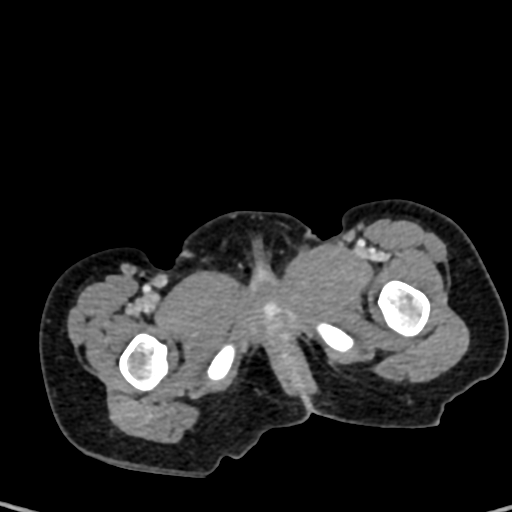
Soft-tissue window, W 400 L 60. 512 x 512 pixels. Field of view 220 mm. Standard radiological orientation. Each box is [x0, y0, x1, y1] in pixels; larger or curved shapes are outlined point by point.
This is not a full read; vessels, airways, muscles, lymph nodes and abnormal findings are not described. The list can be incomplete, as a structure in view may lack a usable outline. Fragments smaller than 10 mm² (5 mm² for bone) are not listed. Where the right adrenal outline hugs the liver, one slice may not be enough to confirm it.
Axial CT, 2-year-old female, contrast given.
Structures:
- Upper right femur: [119, 332, 168, 391]
- Upper left femur: [377, 280, 430, 337]
- Remaining bones: [208, 345, 233, 380]; outline 322,323 328,324 341,330 352,340 351,347 345,351 340,351 330,346 325,341 318,330 318,326
- Body surface (skin): outline 386,199 408,200 427,206 459,226 477,250 510,314 510,354 495,372 457,397 433,423 418,428 386,428 325,418 310,419 268,433 241,455 205,475 195,477 148,473 110,465 85,455 64,435 52,413 42,378 39,329 52,287 73,264 111,248 132,248 164,262 176,254 199,226 236,211 278,212 318,232 329,232 356,206